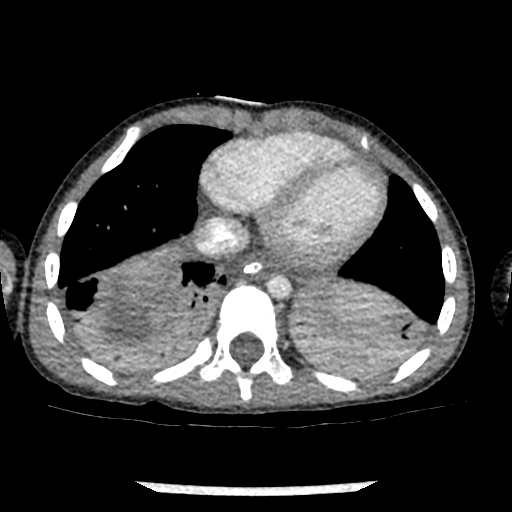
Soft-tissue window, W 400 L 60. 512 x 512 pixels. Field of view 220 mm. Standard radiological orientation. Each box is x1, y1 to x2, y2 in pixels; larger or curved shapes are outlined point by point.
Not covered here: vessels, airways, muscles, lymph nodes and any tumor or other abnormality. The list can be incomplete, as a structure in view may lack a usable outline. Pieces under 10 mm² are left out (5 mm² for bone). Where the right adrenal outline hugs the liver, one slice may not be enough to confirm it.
Axial CT image, 6-year-old boy, IV contrast given.
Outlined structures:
Spinal canal: x1=229 y1=333 x2=263 y2=364. Right lung at outline [180, 124, 208, 126, 230, 135, 213, 147, 199, 165, 194, 197, 196, 214, 191, 226, 159, 243, 124, 255, 112, 265, 82, 275, 75, 281, 94, 284, 90, 301, 80, 309, 69, 306, 66, 295, 70, 285, 60, 286, 58, 283, 60, 257, 64, 239, 82, 199, 105, 174, 122, 164, 144, 137, 160, 128]; x1=185 y1=264 x2=212 y2=282. Left lung: outline [393, 174, 409, 187, 429, 219, 439, 243, 443, 298, 433, 321, 419, 315, 389, 289, 342, 271, 384, 219]. The heart is at outline [284, 129, 319, 131, 344, 138, 362, 149, 381, 175, 385, 198, 379, 219, 349, 255, 330, 267, 316, 270, 296, 267, 265, 245, 224, 228, 202, 205, 200, 175, 206, 161, 218, 147, 251, 134]. Esophagus at x1=238 y1=250 x2=276 y2=275. Liver at outline [174, 243, 180, 246, 179, 253, 169, 278, 160, 293, 143, 307, 134, 308, 122, 303, 116, 294, 115, 288, 117, 270, 135, 258]. Spleen at outline [338, 281, 366, 284, 391, 295, 397, 305, 392, 320, 381, 329, 370, 333, 358, 333, 346, 328, 334, 317, 328, 302, 330, 288]. Skeleton at x1=44 y1=253 x2=59 y2=287; x1=46 y1=302 x2=64 y2=341; x1=57 y1=202 x2=76 y2=235; x1=82 y1=358 x2=115 y2=385; outline [136, 127, 139, 129, 138, 134, 121, 161, 111, 169, 107, 171, 102, 171, 105, 162, 124, 140, 128, 130, 130, 128]; outline [206, 338, 210, 343, 211, 354, 203, 363, 197, 364, 184, 375, 169, 381, 158, 382, 153, 378, 158, 372, 174, 366, 190, 357, 196, 351, 199, 343]; outline [241, 285, 255, 287, 266, 294, 271, 302, 277, 334, 275, 347, 291, 372, 291, 377, 285, 383, 277, 383, 264, 370, 259, 373, 250, 371, 263, 355, 264, 346, 262, 340, 248, 330, 240, 332, 229, 342, 228, 351, 239, 366, 238, 372, 226, 368, 215, 379, 210, 380, 203, 379, 200, 374, 202, 368, 213, 360, 218, 348, 217, 332, 221, 325, 220, 311, 224, 298]; x1=237 y1=376 x2=251 y2=400; x1=316 y1=372 x2=355 y2=391; x1=361 y1=137 x2=367 y2=147; x1=393 y1=349 x2=429 y2=382; x1=414 y1=184 x2=437 y2=220; x1=438 y1=297 x2=455 y2=333; x1=442 y1=246 x2=456 y2=282. Outer skin contour at outline [197, 96, 231, 98, 260, 105, 304, 100, 336, 106, 363, 117, 390, 136, 437, 187, 463, 233, 475, 272, 482, 282, 489, 281, 510, 257, 510, 263, 495, 285, 498, 295, 510, 294, 510, 298, 500, 302, 487, 299, 479, 305, 459, 356, 438, 381, 415, 395, 385, 403, 329, 411, 201, 415, 157, 404, 125, 405, 79, 397, 49, 381, 32, 364, 1, 307, 4, 303, 0, 282, 1, 234, 29, 235, 76, 163, 121, 122, 157, 104].